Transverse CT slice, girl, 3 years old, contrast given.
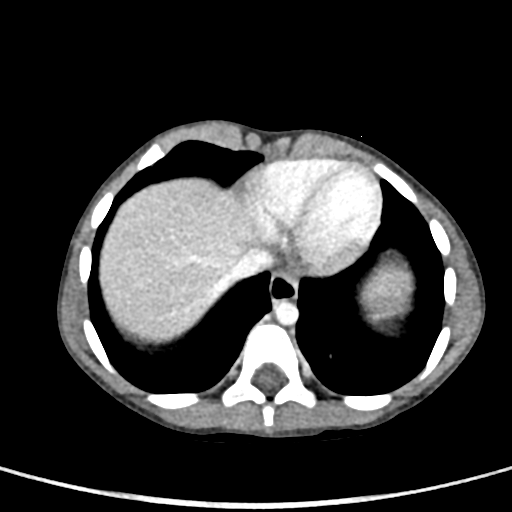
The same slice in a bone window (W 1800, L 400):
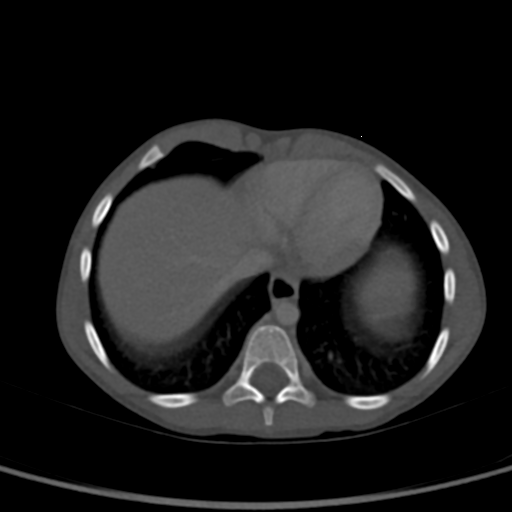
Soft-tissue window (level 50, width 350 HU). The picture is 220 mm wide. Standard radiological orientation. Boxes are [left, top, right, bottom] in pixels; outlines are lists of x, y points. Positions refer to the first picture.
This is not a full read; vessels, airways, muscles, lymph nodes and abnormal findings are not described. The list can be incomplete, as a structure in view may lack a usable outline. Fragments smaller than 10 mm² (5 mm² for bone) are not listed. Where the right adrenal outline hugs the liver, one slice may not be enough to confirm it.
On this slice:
Spinal canal at outline 264,362 272,362 279,365 285,374 285,383 283,387 275,393 262,392 254,384 254,371 258,365. The right lung is at outline 261,276 267,277 265,287 269,308 247,330 227,370 208,387 194,391 162,393 145,389 131,381 111,361 92,318 93,283 103,326 121,354 135,364 135,369 148,368 154,374 168,368 185,367 189,379 192,376 192,350 196,350 199,344 203,349 206,348 205,337 219,316 253,280; outline 185,142 202,142 230,152 250,152 257,155 258,159 226,181 207,173 180,173 149,181 116,203 120,193 135,176 147,168 154,168 177,146. The left lung is at outline 384,181 417,211 439,253 443,271 439,330 421,368 400,385 379,393 343,393 322,381 298,342 297,328 301,315 298,301 303,281 314,283 342,278 344,328 357,346 365,347 375,356 384,356 389,363 398,353 414,345 412,341 424,313 423,271 416,256 406,244 386,235 379,236 384,212. The heart is at outline 279,157 350,159 366,165 376,176 381,189 379,223 364,252 338,272 315,277 293,273 241,203 238,191 245,176 259,164. The esophagus is at outline 274,273 284,273 294,276 298,279 297,296 294,302 281,301 275,304 272,302 269,293 269,285 271,276. Liver at outline 181,178 201,178 231,192 260,241 236,263 227,288 185,333 164,343 135,343 117,327 104,301 99,280 101,249 119,208 129,197 154,184. Spleen: [369, 307, 407, 322]. Stomach at outline 388,249 397,250 409,263 415,281 413,299 409,303 393,309 376,312 361,311 357,305 358,287 368,275 380,254. The bones are at [80, 249, 91, 278]; [84, 323, 107, 364]; [92, 195, 111, 224]; [140, 146, 161, 166]; [151, 394, 194, 407]; outline 263,325 277,326 287,335 295,351 301,383 313,398 310,405 292,400 279,402 276,399 278,393 288,382 288,378 285,372 273,362 261,364 251,376 251,383 262,394 263,398 260,402 243,400 229,405 224,401 224,394 240,375 245,347 251,333 255,328; [264, 408, 272, 423]; [347, 395, 387, 409]; outline 380,165 384,166 398,176 409,187 413,193 413,197 408,198 403,195 391,183 379,174 376,169; [427, 330, 449, 371]; [430, 223, 449, 252]; [444, 271, 455, 301]. Skin surface: outline 208,120 225,120 269,131 311,128 348,136 392,160 451,215 467,239 479,267 485,309 481,327 469,352 426,397 383,423 353,431 283,439 228,434 194,435 170,429 137,413 103,389 72,358 60,334 56,304 66,253 84,211 102,185 147,142 174,128.